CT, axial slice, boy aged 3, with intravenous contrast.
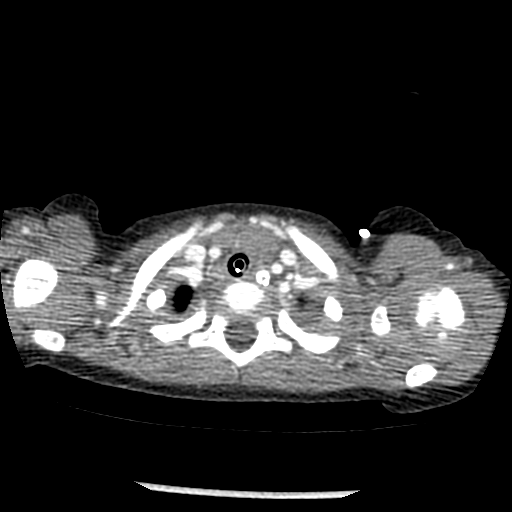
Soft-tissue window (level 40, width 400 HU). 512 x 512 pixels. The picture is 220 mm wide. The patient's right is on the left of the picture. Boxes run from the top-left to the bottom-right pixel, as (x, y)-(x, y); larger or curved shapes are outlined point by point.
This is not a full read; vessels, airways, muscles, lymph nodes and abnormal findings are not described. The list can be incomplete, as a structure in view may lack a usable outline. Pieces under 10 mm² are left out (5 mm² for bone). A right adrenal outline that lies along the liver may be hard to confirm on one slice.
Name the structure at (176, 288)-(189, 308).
Right lung.
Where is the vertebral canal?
Outline (235, 319) (245, 319) (249, 321) (252, 324) (255, 331) (254, 338) (251, 343) (242, 347) (231, 345) (226, 340) (225, 337) (226, 326) (229, 322).
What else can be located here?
Esophagus: (251, 264)-(271, 287)
Bone: outline (28, 260) (41, 260) (51, 265) (56, 272) (57, 280) (51, 292) (42, 301) (29, 306) (17, 307) (14, 303) (13, 297) (14, 281) (21, 265); (33, 330)-(64, 350); (93, 318)-(102, 327); (96, 293)-(108, 307); outline (191, 228) (195, 228) (194, 234) (186, 242) (186, 244) (172, 255) (157, 271) (145, 287) (145, 290) (141, 293) (141, 296) (137, 300) (134, 308) (119, 322) (120, 324) (110, 325) (120, 315) (119, 312) (122, 311) (128, 304) (127, 302) (132, 291) (131, 288) (134, 284) (133, 281) (140, 267) (147, 258) (169, 240) (186, 233); (147, 289)-(165, 311); outline (201, 308) (203, 308) (205, 311) (206, 316) (205, 321) (201, 325) (201, 327) (184, 334) (180, 339) (176, 339) (166, 343) (157, 338) (150, 331) (154, 326) (157, 325) (174, 324) (182, 322) (191, 317) (196, 312) (198, 312); outline (215, 315) (223, 317) (226, 321) (222, 332) (225, 342) (230, 349) (237, 353) (244, 352) (253, 345) (258, 335) (256, 324) (265, 317) (270, 319) (275, 336) (290, 342) (291, 348) (288, 351) (278, 349) (264, 351) (252, 360) (242, 365) (237, 365) (214, 347) (191, 346) (188, 342) (190, 336) (195, 333) (206, 331) (211, 325); outline (238, 281) (253, 284) (263, 291) (263, 297) (253, 306) (254, 309) (247, 309) (245, 311) (238, 313) (229, 305) (223, 297) (226, 295) (224, 291) (230, 285) (235, 284); outline (281, 310) (285, 310) (290, 319) (304, 332) (322, 336) (335, 336) (338, 338) (337, 342) (333, 347) (321, 353) (316, 353) (307, 350) (296, 339) (283, 331) (278, 325) (278, 313); outline (292, 227) (297, 229) (300, 233) (316, 243) (327, 254) (335, 266) (335, 275) (327, 274) (321, 271) (311, 261) (306, 259) (287, 231) (289, 228); (324, 296)-(342, 321); (371, 306)-(390, 335); (406, 364)-(436, 386); outline (444, 287) (452, 290) (457, 296) (461, 304) (464, 320) (459, 325) (457, 325) (455, 327) (458, 328) (455, 329) (442, 326) (437, 316) (434, 316) (424, 326) (420, 325) (416, 320) (420, 297) (427, 292) (434, 292) (437, 294); (437, 331)-(447, 343)
Body surface (skin): outline (66, 195) (86, 198) (101, 218) (115, 228) (181, 208) (247, 202) (308, 210) (346, 230) (355, 231) (384, 210) (408, 208) (419, 212) (501, 269) (510, 278) (510, 303) (489, 359) (474, 386) (460, 399) (422, 412) (399, 413) (359, 401) (192, 400) (103, 385) (27, 360) (17, 346) (1, 306) (4, 301) (0, 281) (1, 217) (17, 208) (44, 204)